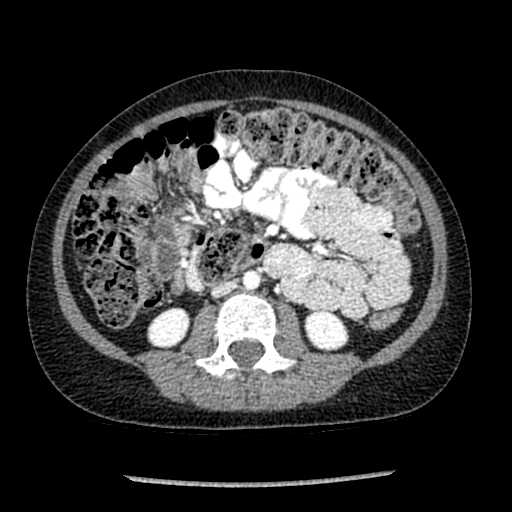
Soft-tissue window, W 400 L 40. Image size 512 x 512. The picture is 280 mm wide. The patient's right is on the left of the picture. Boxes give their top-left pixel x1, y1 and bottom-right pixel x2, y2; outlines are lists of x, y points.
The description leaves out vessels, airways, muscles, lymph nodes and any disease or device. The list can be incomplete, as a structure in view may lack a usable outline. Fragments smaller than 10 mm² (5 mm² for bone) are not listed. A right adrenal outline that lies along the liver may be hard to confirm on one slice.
CT, axial slice, boy aged 5, IV and oral contrast given.
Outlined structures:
- Large intestine: outline [103, 166, 116, 176, 120, 187, 142, 208, 144, 215, 137, 250, 141, 260, 165, 289, 165, 300, 159, 307, 139, 313, 120, 329, 109, 327, 99, 318, 82, 281, 72, 242, 75, 204, 92, 175]; outline [232, 225, 261, 236, 266, 241, 263, 258, 259, 262, 245, 267, 226, 281, 214, 285, 204, 285, 198, 279, 195, 268, 200, 246, 209, 233]; outline [280, 107, 304, 112, 379, 146, 411, 187, 416, 199, 414, 207, 421, 218, 420, 227, 408, 233, 396, 222, 397, 215, 383, 203, 365, 200, 320, 169, 274, 164, 255, 157, 243, 143, 222, 134, 218, 127, 219, 116, 227, 109, 246, 114, 257, 109]; x1=367 y1=307 x2=402 y2=329; about 68.7 cm² on this slice
- Small intestine: outline [211, 111, 217, 113, 215, 126, 219, 134, 235, 141, 265, 165, 318, 170, 363, 202, 386, 208, 403, 234, 403, 246, 411, 260, 409, 297, 396, 305, 372, 309, 357, 321, 333, 309, 308, 308, 290, 301, 282, 293, 279, 281, 263, 268, 270, 248, 277, 242, 286, 242, 319, 254, 328, 251, 325, 246, 317, 241, 300, 240, 268, 219, 243, 209, 207, 207, 177, 169, 169, 168, 164, 172, 155, 169, 155, 186, 160, 196, 158, 205, 195, 230, 204, 232, 197, 246, 193, 272, 205, 290, 198, 292, 185, 288, 175, 295, 170, 282, 160, 277, 142, 258, 139, 241, 145, 210, 123, 186, 107, 161, 125, 142, 159, 124]; about 89.7 cm² on this slice
- Right kidney: x1=148 y1=308 x2=189 y2=347; about 3.8 cm² on this slice
- Left kidney: x1=305 y1=311 x2=347 y2=350; about 4.0 cm² on this slice
- Skeleton: outline [242, 295, 262, 299, 272, 309, 276, 329, 272, 339, 273, 347, 281, 357, 294, 361, 287, 367, 271, 372, 254, 367, 265, 353, 265, 346, 257, 338, 245, 336, 233, 340, 228, 345, 227, 353, 236, 366, 227, 368, 221, 375, 212, 374, 196, 363, 197, 360, 209, 358, 214, 354, 219, 344, 215, 325, 220, 312, 228, 300]
- Outer skin contour: outline [230, 69, 304, 72, 354, 92, 386, 115, 411, 140, 447, 190, 467, 245, 471, 317, 466, 344, 453, 375, 430, 402, 416, 411, 390, 420, 314, 427, 230, 431, 162, 429, 115, 422, 90, 414, 65, 398, 44, 373, 28, 326, 26, 280, 34, 228, 55, 181, 98, 130, 136, 101, 178, 80]